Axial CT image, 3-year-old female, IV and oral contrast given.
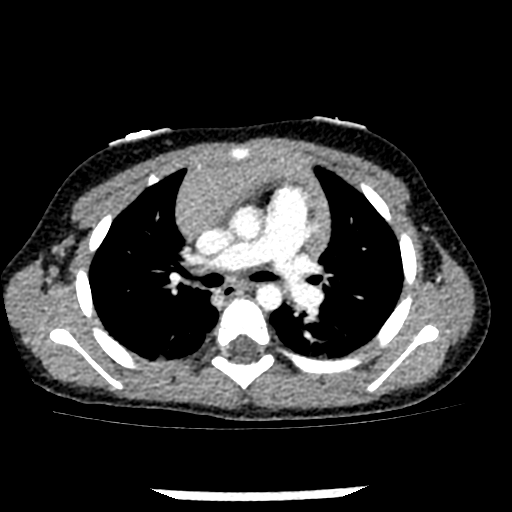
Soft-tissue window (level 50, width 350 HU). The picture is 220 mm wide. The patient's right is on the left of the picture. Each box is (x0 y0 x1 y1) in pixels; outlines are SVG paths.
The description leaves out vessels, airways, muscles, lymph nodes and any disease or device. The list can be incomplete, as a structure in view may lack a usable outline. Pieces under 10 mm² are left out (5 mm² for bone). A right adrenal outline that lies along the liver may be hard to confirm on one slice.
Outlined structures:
- Right lung: outline M177 172L182 175L173 199L172 217L180 242L171 250L172 260L164 265L146 267L143 271L167 277L151 296L165 292L175 298L189 289L194 293L198 290L206 294L205 300L217 317L211 326L201 331V340L192 349L185 342L184 347L173 344L181 325L166 338L150 339L144 347L138 343L127 345L110 332L98 312L90 283L92 264L116 219L149 188Z with a hole M157 203L162 217L160 225L155 228L153 215Z
- Left lung: (271 308 295 334); outline M321 170L337 177L367 201L389 229L399 250V292L375 332L363 341H351L350 330L342 329L329 319L322 307L336 287L350 282L352 277L332 270V264L326 257L334 235V217L318 174Z with a hole M343 289L363 293L369 299L364 304L343 294Z
- Thymus: outline M261 156L299 162L317 179L329 206L331 230L327 244L316 260L311 258L306 248L313 225L308 196L302 187L290 183H275L255 193L192 241L188 242L178 228L176 200L190 168L207 162Z
- Esophagus: (222 281 256 298)
- Bones: outline M57 328H62L68 331L82 349L110 377L118 381L121 387L117 388L112 385L77 350L71 346L53 341L50 338V333Z; (76 271 91 316); (89 216 111 249); outline M95 329L101 330L120 345L131 358L133 366L126 367L118 363L108 355L96 340L94 336Z; (149 176 156 183); outline M266 355L271 356L273 362L266 370L254 378L245 387H242L212 363V361L219 356L233 364L248 365L256 363L263 356Z; (218 299 268 345); outline M293 355L319 361L332 362L338 360L354 359L358 362L352 367L341 371L331 373H315L305 371L299 367L292 359Z; (362 184 389 219); outline M428 325L434 326L437 329L438 333L436 338L416 346L375 389L370 390L368 387L406 350L422 328Z; outline M408 297L410 298L411 302L406 318L397 333L386 344L382 345L378 337L380 330L394 310L403 300Z; (400 234 416 282)
- Skin surface: outline M310 117L353 122L381 136L405 154L475 262L489 299V322L476 354L453 380L415 405L384 413L305 421L233 422L162 410L84 404L48 391L33 378L1 304L4 300L1 269L28 238L62 183L80 164L110 143L135 132L243 126Z